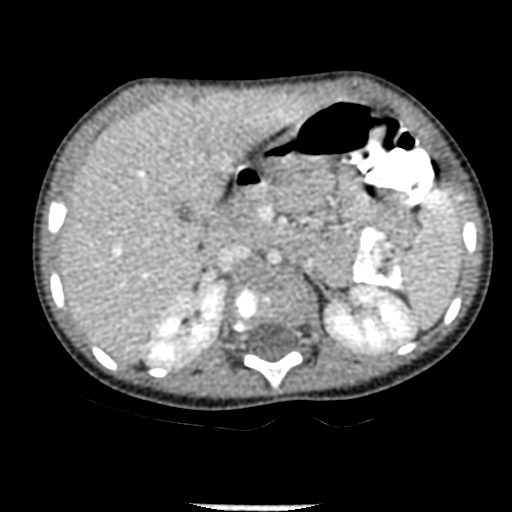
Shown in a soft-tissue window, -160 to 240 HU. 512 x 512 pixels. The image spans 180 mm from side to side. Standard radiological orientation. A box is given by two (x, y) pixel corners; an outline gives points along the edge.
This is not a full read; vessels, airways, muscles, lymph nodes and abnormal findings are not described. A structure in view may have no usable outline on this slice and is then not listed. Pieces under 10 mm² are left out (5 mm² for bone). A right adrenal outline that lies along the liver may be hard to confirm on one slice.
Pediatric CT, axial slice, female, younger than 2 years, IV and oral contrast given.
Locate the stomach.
Outline (341, 100) (361, 101) (375, 110) (375, 127) (364, 146) (340, 156) (284, 160) (262, 158) (261, 154) (265, 148) (287, 135) (309, 114).
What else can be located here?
Liver: outline (268, 93) (309, 94) (317, 101) (232, 165) (223, 193) (203, 230) (194, 277) (170, 292) (154, 309) (144, 330) (139, 354) (134, 358) (116, 357) (74, 317) (65, 289) (64, 245) (69, 206) (74, 179) (83, 157) (109, 124) (146, 106) (172, 100)
Right kidney: outline (203, 282) (214, 282) (225, 287) (223, 318) (216, 339) (194, 362) (183, 369) (167, 371) (148, 365) (143, 357) (143, 344) (154, 316) (171, 295)
Gallbladder: (176, 207)-(187, 216)
Duodenum: outline (243, 158) (249, 159) (264, 174) (269, 188) (264, 195) (244, 203) (236, 219) (243, 224) (268, 228) (303, 228) (337, 242) (347, 250) (351, 259) (348, 286) (331, 287) (304, 261) (283, 249) (260, 252) (237, 242) (227, 243) (219, 250) (215, 278) (197, 278) (206, 228)
Spinal canal: (248, 326)-(294, 359)
Left kidney: outline (355, 285) (382, 288) (403, 300) (415, 316) (415, 336) (394, 350) (379, 355) (355, 353) (333, 339) (324, 325) (324, 309) (331, 302) (345, 300) (349, 289)
Large intestine: outline (384, 117) (396, 118) (403, 122) (419, 139) (436, 165) (435, 183) (416, 205) (374, 187) (353, 165) (345, 162) (346, 158) (365, 149) (375, 140); (353, 226)-(403, 292)
Small intestine: (361, 183)-(377, 199)
Spleen: outline (438, 189) (450, 196) (456, 209) (461, 262) (444, 309) (431, 325) (421, 329) (408, 297) (403, 259) (415, 242) (422, 203)
Bones: (48, 202)-(66, 231); (50, 274)-(63, 306); (93, 348)-(116, 369); (152, 370)-(163, 375); (237, 292)-(254, 316); outline (291, 352) (297, 352) (301, 356) (301, 361) (291, 366) (285, 372) (276, 386) (273, 386) (271, 382) (258, 369) (246, 365) (244, 362) (246, 356) (254, 355) (264, 361) (274, 363) (279, 361); (400, 345)-(412, 352); (445, 298)-(460, 323); (463, 222)-(476, 251)
Skin surface: outline (328, 71) (363, 72) (400, 87) (435, 116) (471, 165) (487, 204) (493, 253) (485, 297) (462, 339) (421, 373) (382, 391) (343, 400) (299, 401) (232, 410) (189, 410) (131, 397) (87, 373) (66, 351) (48, 323) (37, 294) (32, 267) (32, 229) (40, 187) (48, 165) (68, 131) (101, 98) (134, 80) (150, 77) (260, 78)